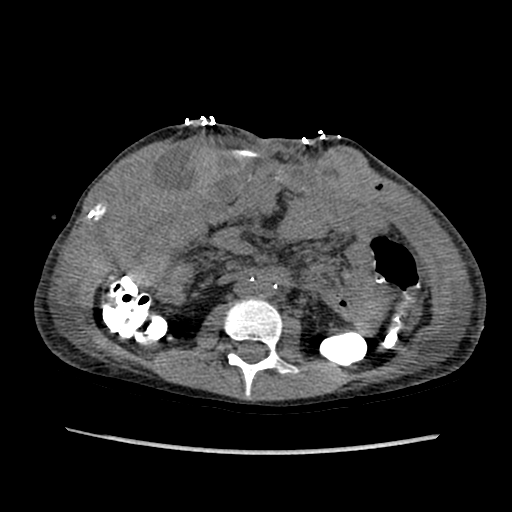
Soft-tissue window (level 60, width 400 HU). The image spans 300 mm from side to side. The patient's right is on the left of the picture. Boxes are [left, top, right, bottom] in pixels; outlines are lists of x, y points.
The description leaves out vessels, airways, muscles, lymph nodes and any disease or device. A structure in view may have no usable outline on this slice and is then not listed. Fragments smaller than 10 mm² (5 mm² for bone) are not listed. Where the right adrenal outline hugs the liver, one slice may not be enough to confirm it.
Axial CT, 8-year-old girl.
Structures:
- Spinal canal: [236, 341, 266, 363]
- Duodenum: outline 270,266 273,269 273,273 270,275 247,275 223,284 219,284 217,282 219,276 226,272 252,267
- Small intestine: outline 285,166 296,166 309,172 389,226 386,231 371,234 366,241 372,258 373,280 395,292 382,326 373,335 366,335 341,319 319,295 299,284 298,275 305,266 304,251 299,245 280,238 253,237 250,256 239,255 209,241 192,239 181,254 193,267 194,274 183,289 183,299 178,304 171,304 151,290 142,288 133,278 136,264 177,221 234,203 246,187 263,177 277,178
- Large intestine: outline 116,279 119,280 124,290 133,297 141,292 148,293 152,297 152,311 167,319 169,333 157,349 147,348 128,339 118,337 104,323 101,316 102,303 109,284; [319, 332, 367, 365]; outline 378,234 392,236 406,245 421,273 425,293 423,313 415,330 402,347 389,355 376,353 375,347 398,299 398,291 391,285 376,281 374,257 369,241
- Skeleton: outline 250,300 264,302 278,314 281,327 274,351 280,359 296,369 295,373 286,371 283,373 276,366 258,370 252,378 249,394 247,394 244,373 238,365 229,362 228,355 232,353 247,364 256,364 268,357 271,350 259,338 233,338 226,331 225,326 230,310 237,304
- Outer skin contour: outline 213,122 222,122 266,138 303,139 321,134 342,136 362,146 422,192 465,241 483,279 485,320 475,348 465,362 452,373 434,381 382,395 303,407 255,407 173,395 86,373 59,359 38,330 34,298 48,253 81,195 123,150 147,134 167,126 204,127